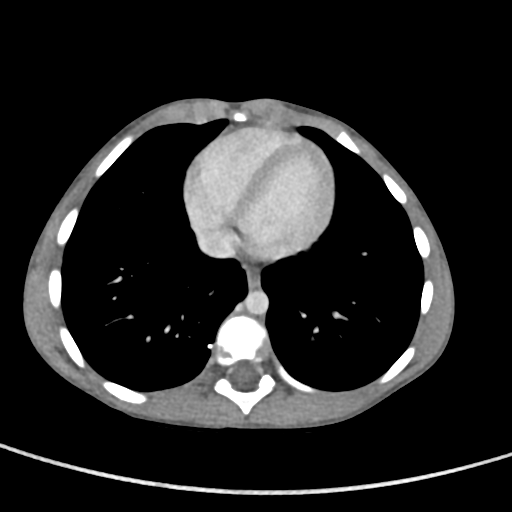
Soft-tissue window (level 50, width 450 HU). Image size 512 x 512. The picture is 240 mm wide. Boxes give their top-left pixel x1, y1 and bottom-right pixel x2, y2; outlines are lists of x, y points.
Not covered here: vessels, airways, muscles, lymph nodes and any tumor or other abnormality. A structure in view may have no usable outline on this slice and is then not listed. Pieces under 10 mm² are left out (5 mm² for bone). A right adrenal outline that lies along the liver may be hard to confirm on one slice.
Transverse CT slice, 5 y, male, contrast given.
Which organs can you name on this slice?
Spinal canal, right lung, left lung, heart and esophagus.
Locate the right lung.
Outline [217, 120, 222, 120, 224, 125, 188, 158, 179, 182, 179, 195, 199, 253, 210, 260, 235, 263, 245, 275, 246, 291, 219, 322, 213, 339, 205, 345, 207, 358, 191, 378, 158, 389, 129, 387, 109, 379, 94, 368, 68, 326, 62, 304, 62, 267, 66, 247, 88, 195, 137, 140, 162, 126, 203, 126] with a hole [119, 273, 124, 277, 122, 282, 110, 286, 105, 284] with a hole [128, 313, 134, 313, 136, 319, 103, 325] with a hole [168, 316, 172, 329, 164, 336, 161, 331].
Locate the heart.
Outline [246, 127, 270, 128, 300, 135, 321, 151, 331, 168, 333, 197, 326, 225, 303, 248, 277, 259, 267, 260, 242, 253, 230, 257, 207, 254, 198, 245, 186, 207, 184, 187, 195, 158, 217, 139].
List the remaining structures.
Spinal canal: outline [243, 360, 250, 362, 260, 374, 260, 378, 257, 385, 247, 391, 243, 391, 236, 388, 229, 381, 230, 374, 233, 368, 237, 363]
Left lung: outline [305, 128, 319, 130, 361, 159, 379, 177, 405, 213, 421, 261, 419, 311, 411, 338, 383, 372, 362, 385, 348, 389, 323, 389, 297, 379, 274, 350, 266, 324, 270, 297, 262, 285, 264, 275, 281, 274, 312, 258, 332, 230, 340, 205, 340, 175, 324, 149, 302, 132] with a hole [330, 309, 336, 309, 351, 321, 335, 320, 329, 314] with a hole [316, 323, 320, 332, 311, 343, 309, 335]
Esophagus: x1=247 y1=268 x2=258 y2=287
Bones: x1=48 y1=270 x2=61 y2=306; x1=57 y1=210 x2=77 y2=244; x1=60 y1=328 x2=83 y2=366; outline [127, 137, 131, 138, 129, 144, 101, 174, 97, 175, 96, 170, 99, 165, 109, 153, 122, 140]; outline [106, 382, 117, 384, 133, 392, 141, 394, 145, 398, 145, 400, 140, 403, 133, 403, 122, 400, 105, 388, 104, 383]; outline [264, 375, 268, 375, 273, 380, 274, 384, 271, 390, 257, 401, 246, 414, 235, 402, 227, 396, 219, 393, 215, 389, 216, 383, 221, 379, 225, 379, 230, 386, 238, 392, 254, 392, 259, 387, 259, 382]; outline [238, 316, 245, 316, 254, 320, 265, 331, 265, 337, 262, 340, 261, 345, 256, 349, 255, 355, 252, 359, 242, 358, 230, 364, 222, 364, 218, 361, 218, 357, 230, 358, 231, 355, 218, 345, 218, 334, 227, 320]; outline [280, 367, 291, 378, 300, 384, 310, 388, 311, 391, 299, 389, 289, 383, 281, 375, 279, 371]; x1=336 y1=132 x2=359 y2=152; outline [409, 348, 413, 348, 414, 351, 410, 360, 392, 378, 383, 382, 381, 380, 385, 374]; x1=384 y1=175 x2=406 y2=203; x1=414 y1=227 x2=429 y2=257; x1=421 y1=281 x2=433 y2=313
Skin surface: outline [198, 98, 230, 102, 281, 100, 333, 118, 363, 138, 404, 181, 440, 241, 453, 286, 454, 311, 449, 338, 440, 355, 425, 371, 371, 407, 336, 423, 298, 429, 194, 431, 157, 425, 124, 414, 66, 380, 43, 359, 26, 329, 23, 294, 32, 252, 50, 215, 89, 161, 122, 130, 161, 106]